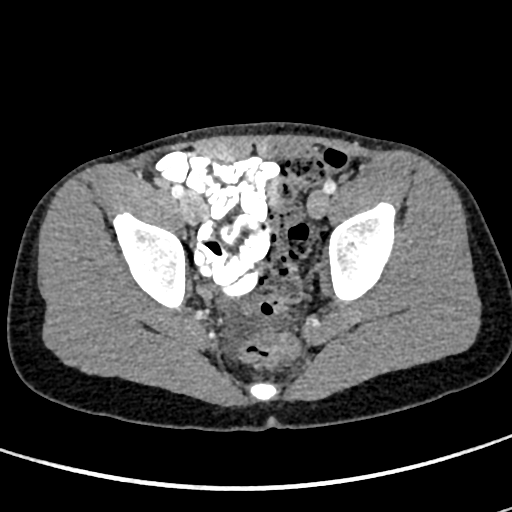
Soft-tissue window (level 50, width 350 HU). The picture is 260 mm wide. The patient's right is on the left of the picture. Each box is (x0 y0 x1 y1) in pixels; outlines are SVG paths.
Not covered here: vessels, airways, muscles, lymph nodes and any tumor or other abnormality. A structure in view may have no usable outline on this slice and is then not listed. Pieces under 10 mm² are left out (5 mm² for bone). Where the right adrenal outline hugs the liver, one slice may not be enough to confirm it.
CT, axial slice, boy aged 8, contrast given.
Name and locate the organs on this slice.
Small intestine: outline M186 151L220 162L259 156L278 165L276 174L264 184L269 245L255 283L237 297L225 294L194 263L196 232L211 217L207 200L190 187L162 176L155 167L166 154Z
Large intestine: outline M325 148L341 150L351 160L344 172L315 187L305 199L303 215L310 228V247L301 266L304 287L301 313L296 320L283 326L256 327L242 312L241 301L255 287L270 249L267 183L278 175L280 164L285 160Z
Rectum: (241 331 302 368)
Bones: outline M125 212L144 223L168 231L181 244L185 280L183 298L178 306L169 307L160 303L134 279L113 224L116 216Z; (251 384 275 399); outline M381 202L390 204L394 209V236L389 255L379 277L371 287L354 299L343 300L336 295L332 283L329 259L331 235L344 221L374 208Z
Skin surface: outline M251 122L317 124L399 142L425 152L451 170L475 199L510 270V361L485 381L426 405L376 419L307 430L215 434L156 429L75 411L30 389L12 364L5 320L22 234L40 199L67 173L95 158L180 132Z